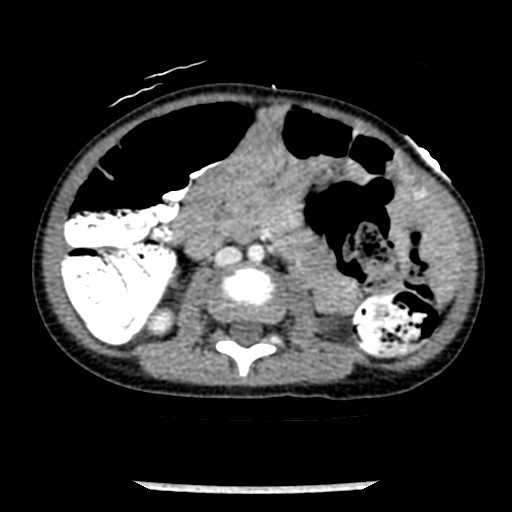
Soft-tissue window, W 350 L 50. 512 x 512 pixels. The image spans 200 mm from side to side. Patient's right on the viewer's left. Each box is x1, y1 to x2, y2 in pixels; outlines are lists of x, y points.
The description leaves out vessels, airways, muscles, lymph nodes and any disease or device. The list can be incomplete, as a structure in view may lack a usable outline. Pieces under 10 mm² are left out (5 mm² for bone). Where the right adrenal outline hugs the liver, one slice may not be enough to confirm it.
Pediatric CT, axial slice, boy, younger than 2 years, with intravenous and oral contrast.
Anatomy:
Small intestine: outline [278, 102, 299, 104, 343, 120, 384, 141, 444, 198, 463, 233, 466, 260, 459, 285, 443, 309, 438, 301, 431, 262, 422, 249, 424, 234, 421, 229, 413, 227, 405, 234, 404, 266, 398, 255, 390, 209, 352, 177, 339, 176, 314, 186, 305, 194, 300, 207, 303, 222, 326, 250, 336, 275, 355, 288, 357, 300, 349, 314, 318, 311, 305, 267, 277, 256, 265, 230, 259, 229, 255, 237, 243, 245, 222, 243, 204, 260, 189, 257, 175, 243, 175, 219, 192, 185, 240, 147, 252, 128, 259, 107]. Large intestine: outline [209, 101, 234, 101, 248, 106, 253, 115, 247, 133, 232, 153, 192, 181, 171, 220, 174, 231, 172, 246, 178, 259, 179, 273, 132, 337, 119, 344, 104, 342, 88, 329, 63, 286, 61, 262, 67, 247, 64, 221, 74, 192, 101, 154, 129, 128, 163, 112]; outline [342, 179, 360, 184, 387, 209, 392, 221, 396, 254, 404, 269, 408, 267, 408, 234, 417, 229, 421, 232, 419, 250, 430, 265, 439, 324, 425, 344, 400, 357, 374, 357, 359, 347, 352, 330, 360, 300, 358, 288, 336, 271, 331, 254, 302, 213, 304, 201, 313, 190]. The right kidney is at x1=148 y1=308 x2=173 y2=335. The skeleton is at outline [226, 340, 230, 340, 243, 348, 250, 348, 256, 344, 265, 343, 272, 345, 275, 348, 275, 350, 271, 353, 262, 355, 254, 359, 250, 363, 246, 374, 240, 375, 238, 364, 235, 359, 230, 355, 219, 351, 216, 347, 216, 344, 218, 342]; x1=224 y1=269 x2=272 y2=304. The outer skin contour is at outline [227, 83, 275, 86, 332, 98, 361, 108, 422, 147, 457, 188, 481, 238, 484, 284, 477, 316, 467, 340, 453, 361, 435, 377, 409, 391, 367, 400, 183, 398, 141, 392, 106, 381, 77, 364, 53, 340, 36, 305, 31, 265, 42, 211, 64, 169, 92, 139, 150, 100, 175, 90].